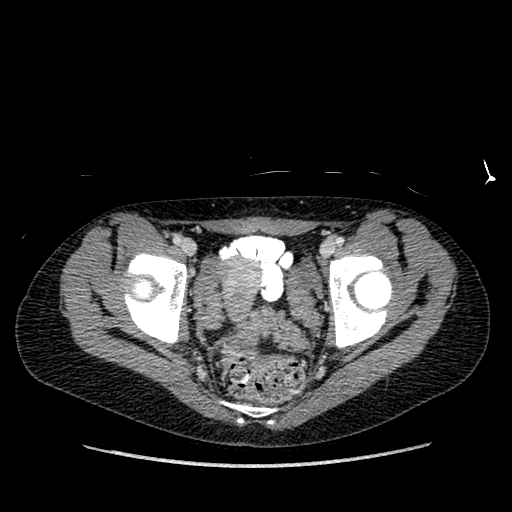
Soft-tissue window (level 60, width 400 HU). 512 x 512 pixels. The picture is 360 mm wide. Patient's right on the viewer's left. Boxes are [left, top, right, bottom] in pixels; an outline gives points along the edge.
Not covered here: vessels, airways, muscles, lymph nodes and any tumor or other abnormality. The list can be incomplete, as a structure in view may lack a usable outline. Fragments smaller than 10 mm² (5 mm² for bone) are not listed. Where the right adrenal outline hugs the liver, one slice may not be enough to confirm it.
Pediatric CT, axial slice, girl, 13 years old, with intravenous and oral contrast.
On this slice:
Head of the right femur: outline 142,281 145,281 149,284 150,291 146,296 140,297 137,295 135,289 136,285
Large bowel: outline 207,290 216,291 219,294 222,306 221,326 211,330 205,329 202,324 202,318 204,314 204,294; outline 262,306 268,306 278,310 290,318 307,337 309,342 308,349 302,352 290,351 281,347 269,337 263,337 255,345 234,343 229,336 236,326 252,311; outline 291,270 296,270 304,277 315,297 316,307 321,313 321,326 315,333 295,319 289,311 286,280
Small bowel: outline 254,236 279,239 283,242 285,249 292,255 291,263 282,269 282,292 273,301 267,301 261,294 260,287 263,272 262,265 256,259 241,255 226,258 220,256 220,250 233,240
Rectum: outline 227,343 246,346 260,353 294,357 303,368 303,388 290,399 276,403 256,403 233,396 226,390 222,380 224,369 222,347
Uterus with cervix: outline 242,259 249,260 257,265 259,284 249,311 245,317 240,321 232,321 228,317 223,303 222,275 226,266 230,262
Head of the left femur: outline 371,273 379,273 385,276 389,281 391,287 389,298 387,301 382,306 375,308 365,306 359,300 356,294 356,285 359,280 362,277
Remaining bones: outline 142,253 172,259 186,268 178,336 175,341 170,343 151,336 139,328 133,321 125,302 125,296 128,294 133,300 148,303 165,290 152,275 129,271 130,262; outline 223,401 231,404 248,405 251,407 258,408 275,408 275,410 265,415 259,415 262,413 261,411 251,411 250,413 256,416 254,416 221,403; outline 352,255 374,256 381,261 382,269 370,273 363,271 355,276 346,286 349,298 363,311 371,313 376,308 381,311 384,310 386,316 380,328 373,335 354,344 339,347 335,342 329,267 332,261
Body surface (skin): outline 216,196 369,198 405,206 429,219 470,258 485,288 489,303 489,336 480,361 456,387 382,425 341,439 291,449 229,447 174,435 49,387 29,372 16,343 18,307 37,271 71,234 119,206